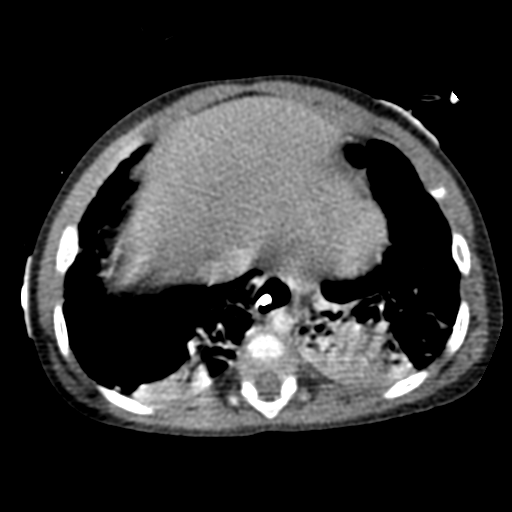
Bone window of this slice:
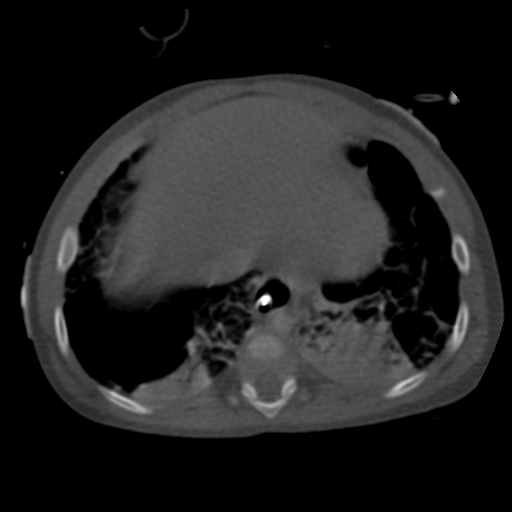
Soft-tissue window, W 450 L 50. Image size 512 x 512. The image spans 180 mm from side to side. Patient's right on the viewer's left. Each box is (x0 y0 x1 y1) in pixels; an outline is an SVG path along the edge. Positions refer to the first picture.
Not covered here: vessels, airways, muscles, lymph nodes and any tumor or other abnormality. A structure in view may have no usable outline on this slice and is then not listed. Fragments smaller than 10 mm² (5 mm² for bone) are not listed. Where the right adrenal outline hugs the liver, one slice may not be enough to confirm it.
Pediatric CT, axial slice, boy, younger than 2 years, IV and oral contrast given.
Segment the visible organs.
Spinal canal: (254 370 281 394). The right lung is at outline M140 150L143 151L140 157L127 173L135 187L119 203V219L101 228L104 232L102 253L96 251L95 275L105 293L118 299H140L157 297L177 287L238 283L247 294L248 301L243 308L248 315L249 326L237 339L228 335L221 322L209 331L196 326L185 344L187 357L176 369L125 392L116 385L108 387L99 383L80 365L68 337L64 295L66 275L82 250L80 224L84 214L108 178Z. The left lung is at outline M372 140L393 146L413 167L423 189L436 203L447 223L451 258L458 272V305L451 329L440 351L430 353L431 359L419 366L395 337L384 312L385 301L382 298L374 299L373 295H367L336 301L325 294L328 284L355 282L381 266L394 244L389 219L374 195L367 169L355 165L347 156L350 146L364 147Z. Heart at outline M335 172L349 174L364 185L385 223V242L373 264L363 273L339 279L307 270L290 249V229L298 204L315 183Z. Esophagus at (250 273 293 319). Liver: outline M251 96L292 100L323 116L340 131L337 142L339 163L314 180L294 204L287 223L285 251L263 257L253 247H241L212 256L189 280L117 287L118 261L144 169L162 135L173 124L192 114Z. The skeleton is at (54 305 67 354); (56 226 77 272); (100 388 153 414); (227 393 239 406); outline M285 376H292L295 379L296 387L294 392L287 401L272 417L266 416L251 404L242 394L243 382L249 381L255 388L257 397L260 400L264 402H273L281 396V388Z; (247 334 282 360); (385 372 426 397); (433 190 442 195); (449 303 468 351); (452 234 470 273). The outer skin contour is at outline M275 74L330 80L395 106L437 141L457 169L483 218L501 289L503 318L483 372L471 390L449 403L374 423L329 429L197 437L137 431L87 417L67 403L54 388L26 327V267L54 199L93 143L145 102L186 84Z.